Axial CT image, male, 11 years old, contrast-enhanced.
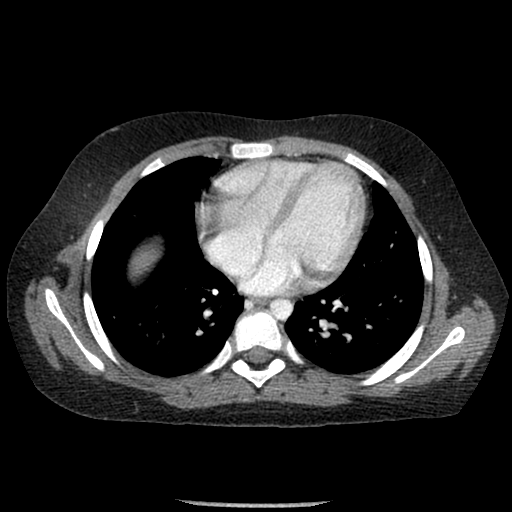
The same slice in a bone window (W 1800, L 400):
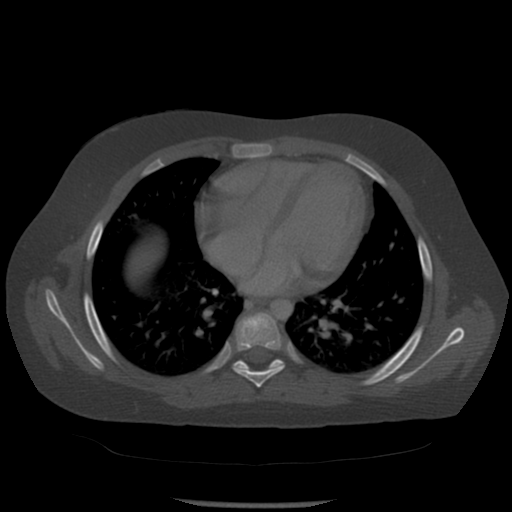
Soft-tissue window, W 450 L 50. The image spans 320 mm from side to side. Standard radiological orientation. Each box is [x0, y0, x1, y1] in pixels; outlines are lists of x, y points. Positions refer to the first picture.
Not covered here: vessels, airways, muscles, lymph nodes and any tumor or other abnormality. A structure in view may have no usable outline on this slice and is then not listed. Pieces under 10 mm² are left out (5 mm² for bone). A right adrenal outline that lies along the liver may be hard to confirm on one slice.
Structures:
[{"structure": "spinal canal", "location": ["[248, 348, 268, 362]"]},
{"structure": "right lung", "location": ["outline 187,158 212,158 219,163 193,200 193,227 203,259 227,279 234,288 231,294 242,298 242,303 221,348 209,360 185,373 161,375 128,360 108,336 92,296 92,268 104,229 130,191 143,178 with a hole 149,222 166,231 168,253 152,278 150,295 142,298 125,285 122,270 125,255 139,236 137,229 with a hole 200,285 216,287 220,292 214,297 with a hole 213,303 223,305 221,309 214,310 212,316 216,324 209,328 201,317 201,311 with a hole 198,326 204,331 202,338 193,334 with a hole 162,331 166,336 157,347 155,341"]},
{"structure": "left lung", "location": ["outline 375,183 395,203 415,239 423,280 421,309 408,337 380,363 360,371 333,371 314,362 293,343 286,323 296,304 309,296 323,306 328,302 322,291 341,276 370,228 374,217 with a hole 343,292 346,293 342,301 355,309 349,314 342,310 329,314 329,300 with a hole 313,314 325,315 335,321 353,336 352,341 345,345 334,331 329,339 318,339 318,348 313,345 313,335 307,330 316,323 307,321 with a hole 366,321 374,327 373,330 363,330"]},
{"structure": "heart", "location": ["outline 274,158 304,158 337,164 352,172 361,185 363,220 353,253 335,279 314,291 294,295 259,295 244,291 233,285 212,264 200,241 198,213 210,184 240,164"]},
{"structure": "esophagus", "location": ["[252, 298, 268, 309]"]},
{"structure": "liver", "location": ["[127, 241, 164, 278]"]},
{"structure": "bones", "location": ["outline 46,290 50,290 54,294 59,308 73,333 84,348 99,359 103,365 102,369 97,368 90,362 77,344 68,328 52,313 46,302", "outline 86,295 91,300 99,324 107,340 111,354 114,358 113,359 108,356 102,349 92,333 84,309 84,297", "outline 99,221 102,223 101,235 94,252 90,257 88,257 86,255 88,240 94,226", "[142, 159, 163, 174]", "outline 226,343 228,343 231,347 229,357 222,365 215,369 207,371 206,370 219,356", "[232, 144, 271, 157]", "outline 276,359 279,359 283,362 283,368 267,378 260,386 257,386 252,381 237,373 232,368 232,365 235,362 241,360 247,365 250,370 262,371 267,369 269,365", "[236, 312, 281, 350]", "[286, 342, 299, 361]", "outline 348,154 355,156 371,166 385,182 381,183 355,165 346,161 346,157", "outline 419,328 421,328 421,336 419,341 410,356 401,366 393,373 379,381 371,384 364,383 394,356", "outline 456,327 460,327 464,331 464,336 460,342 446,347 415,373 403,381 396,381 396,378 398,376 410,372 424,362 444,342 449,333", "[418, 238, 431, 279]"]},
{"structure": "skin surface", "location": ["outline 175,110 269,120 323,114 370,116 409,130 435,153 449,172 508,293 491,355 472,391 455,412 444,417 317,427 175,425 87,417 56,404 40,391 22,359 8,318 6,279 14,249 71,161 92,138 126,120"]}]